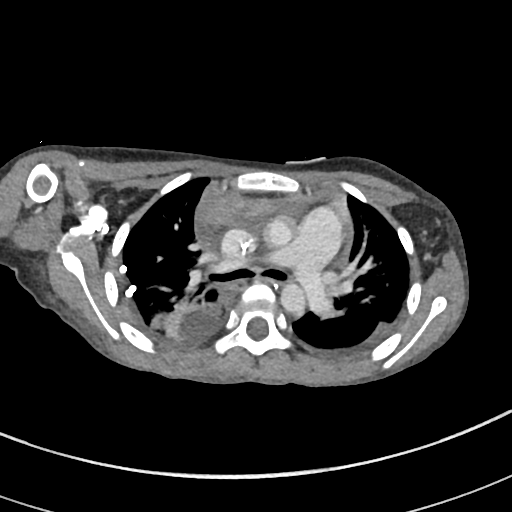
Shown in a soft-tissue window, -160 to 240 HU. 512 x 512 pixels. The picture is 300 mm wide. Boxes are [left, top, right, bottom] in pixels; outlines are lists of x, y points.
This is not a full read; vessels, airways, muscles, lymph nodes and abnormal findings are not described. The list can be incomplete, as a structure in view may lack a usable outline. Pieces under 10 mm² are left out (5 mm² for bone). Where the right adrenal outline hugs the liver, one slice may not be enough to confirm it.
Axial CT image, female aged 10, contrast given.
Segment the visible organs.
- Spinal canal: [247, 318, 267, 340]
- Right lung: outline 199,178 207,181 193,207 193,237 185,246 190,253 187,259 193,261 185,270 187,282 177,288 161,282 147,285 146,290 154,288 170,295 149,314 144,313 134,297 138,286 128,276 124,245 132,229 161,198 with a hole 178,216 182,223 176,232 173,223
- Left lung: outline 350,197 375,210 397,235 407,260 407,287 392,319 379,319 365,338 352,345 319,347 303,339 294,330 294,323 310,313 320,322 335,320 343,317 351,306 370,305 376,297 374,293 360,299 355,297 369,287 359,285 358,279 383,262 377,260 373,253 362,260 370,232 364,223 361,224 361,243 353,254 356,228 348,205
- Thymus: [244, 203, 276, 218]
- Esophagus: [261, 277, 284, 291]
- Bones: [26, 163, 58, 202]; outline 62,252 71,252 80,261 83,268 85,284 89,294 105,321 118,334 116,338 110,334 98,317 77,276 68,270 63,264 61,253; [104, 272, 117, 305]; outline 125,223 127,223 129,226 127,235 120,250 116,255 114,255 112,253 112,245 114,242 114,238 117,232; outline 122,322 130,325 142,333 150,341 152,351 145,351 135,346 123,334 120,326; [161, 173, 190, 193]; outline 255,310 270,312 272,314 273,322 277,331 284,339 289,342 289,344 284,348 272,347 261,354 254,354 240,345 230,347 223,352 218,351 216,348 216,343 230,334 240,324 246,312 with a hole 256,315 263,317 268,322 267,336 257,342 251,339 246,332 248,321; [227, 311, 237, 327]; [238, 172, 297, 191]; [243, 284, 274, 302]; [278, 314, 285, 327]; [342, 183, 365, 201]; outline 395,334 400,335 400,339 395,348 385,357 380,359 374,359 373,351 381,343; outline 439,296 443,297 446,301 446,306 443,310 435,315 429,321 416,340 403,354 390,366 385,367 384,364 403,349 418,332 429,315 432,302; [398, 228, 413, 253]; [407, 283, 420, 313]
- Skin surface: outline 52,144 160,149 286,164 309,164 323,157 353,156 383,164 435,196 453,216 463,241 469,281 463,318 453,334 418,363 387,377 353,385 216,384 165,377 121,365 98,352 37,302 0,263 1,164 32,148